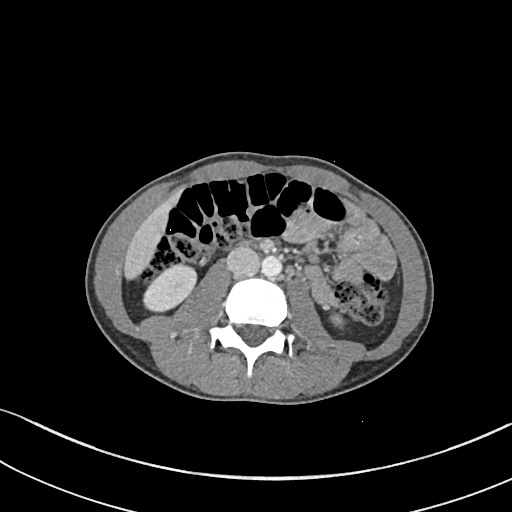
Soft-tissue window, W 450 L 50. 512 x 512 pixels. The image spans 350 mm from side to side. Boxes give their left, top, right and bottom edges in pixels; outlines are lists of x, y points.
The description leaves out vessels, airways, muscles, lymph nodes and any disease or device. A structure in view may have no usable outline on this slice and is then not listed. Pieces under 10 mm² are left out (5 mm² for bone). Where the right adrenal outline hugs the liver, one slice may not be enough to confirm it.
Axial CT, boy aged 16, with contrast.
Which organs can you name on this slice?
Liver, duodenum, small intestine, large intestine, right kidney and left kidney.
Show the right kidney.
Outline (176, 264) (189, 266) (195, 271) (196, 281) (191, 291) (181, 302) (172, 308) (159, 312) (147, 309) (142, 300) (144, 292) (162, 272).
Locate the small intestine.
Outline (291, 178) (335, 191) (362, 209) (397, 254) (397, 267) (391, 278) (385, 281) (369, 270) (357, 279) (340, 277) (331, 285) (331, 296) (340, 310) (329, 309) (314, 298) (303, 267) (319, 263) (332, 269) (337, 262) (336, 237) (332, 231) (327, 230) (305, 244) (290, 244) (280, 236) (252, 239) (250, 221) (253, 213) (262, 206) (273, 204).
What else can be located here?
Liver: outline (180, 189) (181, 191) (175, 204) (167, 212) (163, 232) (155, 245) (148, 262) (137, 275) (128, 279) (124, 274) (124, 262) (128, 245) (134, 233) (149, 214)
Duodenum: left=235, top=239, right=251, bottom=246
Large intestine: outline (270, 170) (285, 174) (288, 180) (273, 202) (253, 210) (246, 238) (239, 239) (206, 263) (196, 267) (174, 264) (148, 282) (138, 282) (164, 234) (170, 211) (188, 186) (205, 180) (239, 178); outline (366, 272) (370, 272) (378, 277) (389, 295) (389, 301) (384, 310) (382, 320) (377, 325) (373, 326) (358, 321) (339, 304) (333, 294) (336, 282) (344, 278) (358, 280)
Left kidney: left=330, top=312, right=345, bottom=328
Skeleton: outline (228, 325) (231, 326) (232, 329) (246, 345) (254, 348) (262, 344) (278, 330) (285, 337) (283, 342) (283, 349) (280, 353) (271, 350) (261, 353) (255, 359) (252, 365) (251, 374) (248, 375) (247, 359) (240, 349) (232, 346) (224, 347) (217, 338) (214, 341) (213, 347) (211, 347) (212, 337) (210, 330) (212, 328) (224, 328); outline (250, 278) (271, 282) (283, 292) (287, 313) (276, 326) (267, 326) (259, 323) (237, 324) (230, 322) (224, 304) (234, 285); left=288, top=335, right=293, bottom=355
Outer skin contour: outline (226, 152) (308, 156) (324, 160) (379, 192) (406, 217) (419, 236) (429, 260) (433, 302) (425, 329) (398, 364) (364, 385) (317, 401) (291, 405) (216, 401) (183, 393) (158, 381) (131, 363) (108, 340) (92, 315) (86, 295) (86, 266) (101, 227) (127, 198) (151, 181) (202, 158)